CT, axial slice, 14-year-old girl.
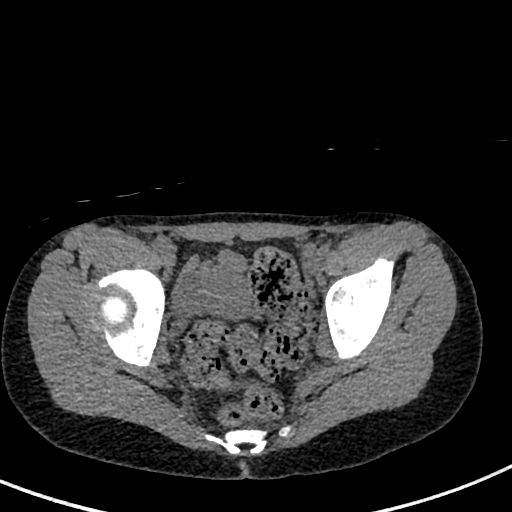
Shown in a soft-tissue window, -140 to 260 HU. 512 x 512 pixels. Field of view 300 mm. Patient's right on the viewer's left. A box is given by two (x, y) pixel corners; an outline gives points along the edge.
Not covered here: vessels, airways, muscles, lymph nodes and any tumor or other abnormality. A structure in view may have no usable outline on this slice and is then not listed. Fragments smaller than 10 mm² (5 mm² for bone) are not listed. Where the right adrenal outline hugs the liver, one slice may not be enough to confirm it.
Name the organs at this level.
Right femoral head, small intestine, large intestine and rectum.
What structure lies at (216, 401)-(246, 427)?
Rectum.
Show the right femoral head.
At (100, 295)-(128, 325).
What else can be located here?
Small intestine: outline (223, 249) (238, 252) (247, 259) (244, 278) (252, 309) (251, 316) (234, 322) (209, 315) (195, 317) (178, 339) (170, 342) (169, 329) (173, 320) (170, 294) (175, 282) (185, 272) (195, 270)
Large intestine: outline (264, 245) (277, 246) (294, 257) (311, 296) (312, 327) (305, 360) (294, 371) (284, 370) (274, 386) (285, 401) (283, 415) (276, 421) (256, 424) (246, 412) (242, 391) (221, 393) (193, 387) (182, 374) (179, 353) (184, 335) (199, 319) (212, 318) (231, 326) (252, 318) (254, 309) (247, 271) (255, 250)
Other bones: outline (135, 269) (145, 270) (154, 275) (159, 280) (164, 295) (163, 312) (155, 346) (148, 364) (140, 366) (118, 357) (105, 336) (106, 331) (115, 337) (133, 327) (133, 319) (137, 311) (133, 296) (115, 283) (101, 287) (98, 284) (104, 277) (115, 272); outline (239, 430) (258, 430) (264, 432) (265, 433) (261, 438) (265, 442) (263, 448) (260, 451) (253, 453) (251, 452) (251, 450) (257, 445) (250, 441) (241, 441) (234, 444) (239, 451) (237, 453) (232, 453) (222, 444) (209, 440) (206, 437) (207, 435) (212, 436) (226, 443) (226, 434) (232, 431); outline (379, 258) (393, 263) (388, 304) (369, 343) (358, 354) (341, 358) (332, 340) (327, 320) (327, 293) (338, 280) (368, 268)
Outer skin contour: outline (361, 211) (404, 214) (434, 230) (466, 268) (479, 307) (483, 339) (473, 387) (445, 425) (411, 445) (363, 465) (318, 475) (234, 482) (164, 475) (97, 461) (56, 447) (26, 422) (1, 384) (1, 315) (28, 259) (62, 230) (117, 214) (272, 212) (322, 216)